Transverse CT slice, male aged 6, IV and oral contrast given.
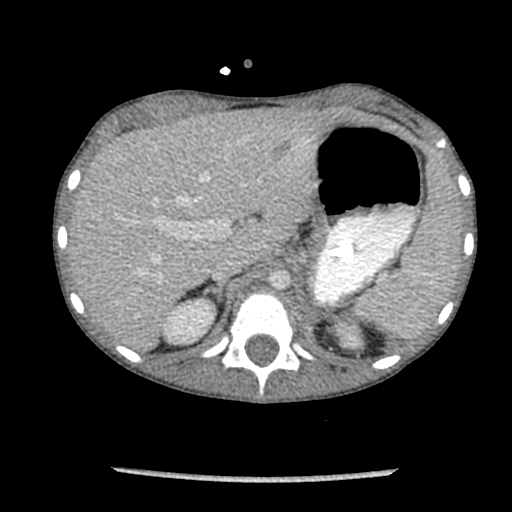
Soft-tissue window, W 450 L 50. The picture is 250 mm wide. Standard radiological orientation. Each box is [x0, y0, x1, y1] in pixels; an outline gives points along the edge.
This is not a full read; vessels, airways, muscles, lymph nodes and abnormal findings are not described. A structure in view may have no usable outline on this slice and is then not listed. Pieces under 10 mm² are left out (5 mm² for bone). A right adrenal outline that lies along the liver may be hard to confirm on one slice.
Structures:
Liver: outline 330,107 352,107 383,116 408,130 417,140 388,127 359,121 340,121 323,127 313,144 309,214 279,247 231,276 197,285 182,294 165,311 156,341 149,349 131,347 100,325 86,305 74,275 70,230 78,189 101,149 132,132 186,118 236,110. Right kidney: outline 194,299 208,300 214,305 215,317 213,322 200,336 189,343 179,345 168,343 164,338 164,324 166,319 177,306. Spinal canal: outline 258,334 271,335 276,339 278,343 277,355 274,360 266,367 259,367 253,363 245,350 245,342 247,338. The stomach is at outline 350,124 381,128 417,148 424,170 424,202 417,225 396,259 344,304 323,310 311,303 306,290 306,253 315,205 316,145 324,130. Left kidney at outline 348,323 355,324 362,332 362,345 360,349 357,351 345,349 341,347 338,343 338,326. The spleen is at outline 426,145 443,157 457,186 462,212 462,251 457,276 446,301 427,329 410,340 372,325 354,310 354,305 367,290 386,282 397,272 418,231 428,203 428,162 423,148. The skeleton is at [57, 226, 67, 248]; [68, 170, 80, 189]; [70, 293, 83, 312]; [116, 346, 139, 361]; [204, 337, 228, 356]; outline 254,294 273,296 282,305 292,330 289,347 299,364 295,370 276,368 270,371 265,378 261,393 260,381 253,370 237,366 227,367 222,361 232,341 231,327 237,313 241,305 with a hole 255,333 266,333 273,336 280,347 276,358 265,367 255,365 245,353 245,341; [294, 344, 310, 358]; [373, 355, 399, 369]; [438, 141, 443, 145]; [438, 302, 452, 323]; [458, 175, 469, 195]; [464, 233, 473, 254]. The outer skin contour is at outline 348,82 380,88 430,118 451,141 471,180 477,214 475,260 457,312 437,341 406,367 374,385 338,397 293,403 247,403 186,393 130,371 99,349 74,320 64,300 52,249 52,218 58,186 68,163 90,129 119,104 164,90 275,97.